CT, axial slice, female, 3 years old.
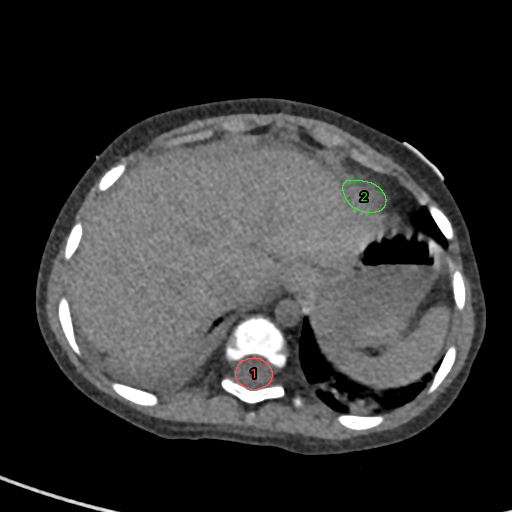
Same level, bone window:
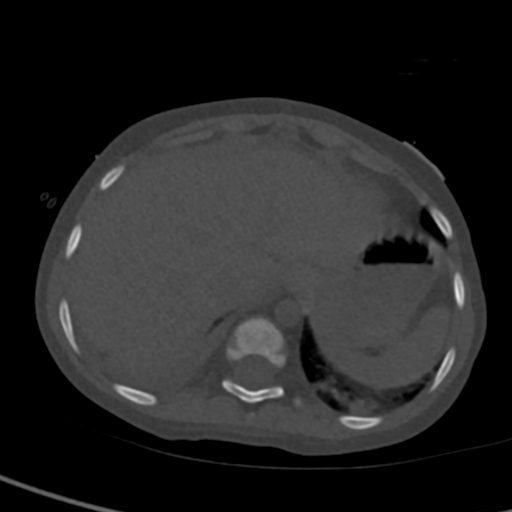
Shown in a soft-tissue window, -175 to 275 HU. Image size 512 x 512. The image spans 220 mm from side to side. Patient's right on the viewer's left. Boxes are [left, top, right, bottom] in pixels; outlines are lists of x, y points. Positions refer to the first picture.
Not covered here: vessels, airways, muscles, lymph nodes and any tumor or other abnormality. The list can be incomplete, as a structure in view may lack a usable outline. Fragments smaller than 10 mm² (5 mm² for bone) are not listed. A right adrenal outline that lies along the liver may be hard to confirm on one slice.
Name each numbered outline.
1: spinal canal
2: heart
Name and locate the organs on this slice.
Liver: outline 228,143 277,146 323,166 337,179 341,195 351,209 365,214 381,214 384,224 350,264 289,263 273,284 216,315 179,363 156,374 132,371 95,348 83,334 74,315 66,278 84,232 111,193 142,164 179,150
Spinal canal: [235, 357, 272, 389]
Esophagus: [283, 263, 314, 292]
Left lung: [300, 326, 325, 381]; [322, 394, 340, 409]; [402, 387, 418, 400]; [420, 209, 443, 242]
Stomach: outline 389,227 415,232 439,246 442,263 435,280 400,338 374,347 322,346 311,321 318,305 313,291 316,269 351,267 367,244
Spleen: outline 442,303 449,306 450,318 439,352 426,371 407,383 396,386 364,383 340,370 329,355 329,348 342,347 379,357 408,335 429,308
Heart: [342, 180, 386, 212]
Bones: [59, 299, 78, 352]; [65, 224, 81, 257]; [99, 165, 123, 190]; [114, 384, 156, 405]; outline 224,380 229,380 251,391 279,386 282,388 283,394 277,397 267,397 259,401 248,402 244,401 235,394 225,389 222,385 222,382; [228, 318, 284, 365]; [339, 415, 381, 429]; [430, 348, 455, 391]; [431, 207, 452, 237]; [453, 272, 465, 308]
Skin surface: outline 242,98 294,100 353,118 416,149 434,165 449,189 465,223 477,264 484,297 485,328 469,374 457,396 437,419 418,433 386,446 333,455 304,455 211,439 165,438 122,419 90,399 64,374 48,349 36,312 38,271 56,217 86,170 114,139 146,118 185,106